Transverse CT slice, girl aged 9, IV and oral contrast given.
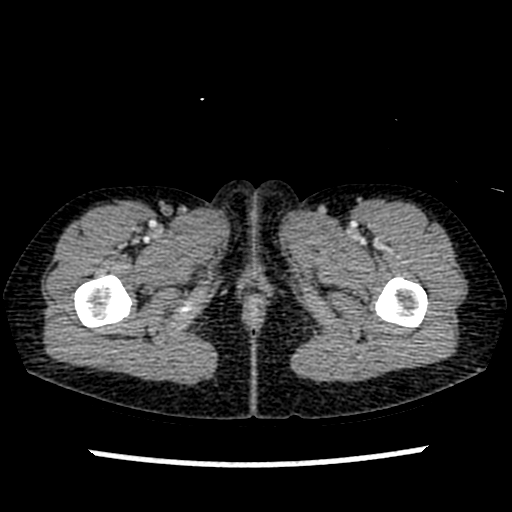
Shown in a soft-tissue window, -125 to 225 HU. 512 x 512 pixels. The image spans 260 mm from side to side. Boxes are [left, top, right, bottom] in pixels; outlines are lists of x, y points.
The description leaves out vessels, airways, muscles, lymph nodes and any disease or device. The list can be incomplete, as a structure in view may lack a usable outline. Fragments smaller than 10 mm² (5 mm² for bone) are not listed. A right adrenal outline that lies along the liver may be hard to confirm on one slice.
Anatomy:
The right proximal femur is at [74, 276, 131, 327]; about 5.9 cm² on this slice. Left proximal femur at [375, 278, 427, 327]; about 5.2 cm² on this slice. Outer skin contour at outline 237,180 280,181 301,193 343,184 399,184 419,189 444,203 482,249 505,295 499,332 483,368 453,387 381,411 329,419 234,421 187,419 137,411 63,389 29,370 16,344 2,290 29,241 57,209 76,196 99,188 167,186 203,196.